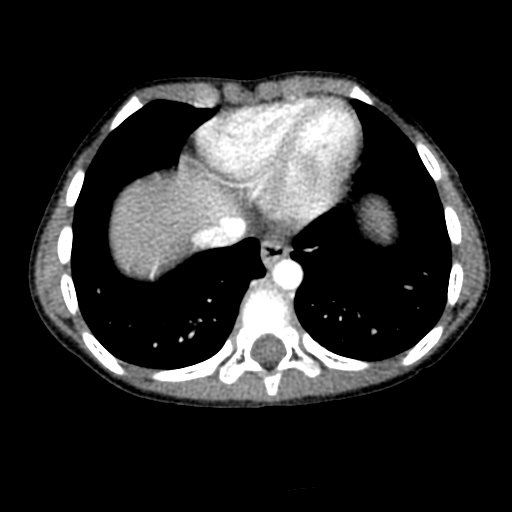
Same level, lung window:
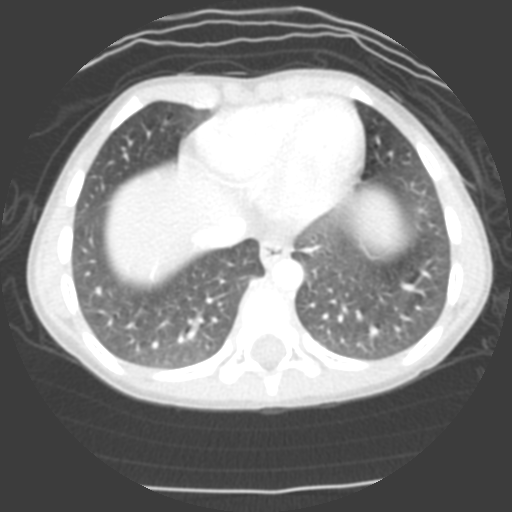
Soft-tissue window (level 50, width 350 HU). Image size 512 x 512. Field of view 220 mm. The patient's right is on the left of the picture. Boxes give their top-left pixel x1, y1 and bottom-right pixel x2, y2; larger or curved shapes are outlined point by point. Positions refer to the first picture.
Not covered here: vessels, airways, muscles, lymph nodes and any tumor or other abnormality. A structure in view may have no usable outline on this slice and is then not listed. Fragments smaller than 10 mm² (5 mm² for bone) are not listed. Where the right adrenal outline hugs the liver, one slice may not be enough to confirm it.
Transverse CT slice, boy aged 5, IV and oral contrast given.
Outlined structures:
- Spinal canal: x1=251 y1=336 x2=284 y2=366
- Right lung: outline [155, 101, 181, 103, 205, 110, 208, 114, 182, 140, 173, 161, 128, 180, 112, 196, 105, 219, 104, 241, 113, 271, 124, 282, 149, 287, 160, 283, 197, 256, 230, 248, 249, 239, 257, 243, 263, 267, 263, 273, 247, 283, 231, 328, 220, 347, 203, 359, 177, 366, 145, 365, 111, 352, 84, 317, 72, 263, 76, 205, 93, 160, 115, 129]; 42.8 cm²
- Left lung: outline [356, 102, 382, 114, 414, 148, 434, 186, 449, 244, 445, 300, 437, 319, 411, 345, 378, 358, 350, 356, 330, 349, 302, 324, 295, 303, 297, 292, 306, 278, 306, 270, 293, 254, 297, 251, 311, 254, 318, 250, 319, 237, 327, 231, 342, 229, 370, 257, 392, 254, 407, 240, 406, 223, 394, 199, 380, 188, 362, 185, 360, 175, 364, 164, 365, 137]; 39.0 cm²
- Heart: outline [304, 97, 332, 97, 346, 102, 359, 123, 361, 149, 353, 178, 339, 199, 305, 224, 290, 227, 267, 220, 239, 185, 203, 157, 196, 147, 195, 134, 200, 126, 224, 112]; 28.3 cm²
- Esophagus: x1=262 y1=241 x2=289 y2=262
- Liver: outline [183, 156, 212, 173, 233, 191, 246, 215, 248, 232, 233, 244, 206, 247, 191, 253, 154, 280, 129, 277, 116, 264, 110, 247, 114, 202, 132, 182, 151, 173, 175, 169]; x1=355 y1=192 x2=397 y2=245; 24.1 cm²
- Bones: x1=57 y1=227 x2=71 y2=263; x1=61 y1=275 x2=77 y2=313; x1=66 y1=172 x2=83 y2=205; outline [85, 332, 91, 335, 115, 359, 122, 370, 121, 373, 112, 371, 93, 354, 84, 341, 83, 335]; x1=112 y1=97 x2=141 y2=128; outline [228, 340, 230, 341, 232, 346, 231, 351, 218, 363, 211, 373, 201, 377, 180, 381, 160, 380, 154, 377, 156, 374, 160, 372, 185, 368, 203, 362, 220, 351]; outline [258, 290, 272, 291, 275, 292, 275, 296, 280, 295, 286, 306, 287, 312, 284, 317, 287, 325, 298, 335, 299, 349, 311, 360, 311, 366, 319, 371, 314, 376, 310, 376, 297, 367, 284, 369, 276, 391, 272, 395, 268, 393, 265, 382, 253, 370, 244, 370, 231, 383, 220, 379, 221, 368, 237, 351, 236, 338, 243, 327, 244, 308, 251, 294] with a hole [264, 332, 275, 333, 286, 346, 287, 353, 274, 371, 263, 370, 249, 356, 252, 342]; outline [304, 334, 307, 334, 316, 343, 329, 352, 345, 358, 357, 360, 366, 365, 361, 369, 356, 370, 344, 370, 330, 367, 317, 356, 307, 350, 303, 343]; x1=350 y1=87 x2=370 y2=103; outline [437, 327, 441, 328, 441, 333, 437, 341, 422, 356, 411, 363, 405, 364, 403, 362, 408, 354, 427, 334]; x1=418 y1=144 x2=440 y2=179; x1=445 y1=207 x2=461 y2=243; x1=448 y1=264 x2=462 y2=303
- Skin surface: outline [298, 70, 332, 71, 360, 80, 412, 119, 447, 158, 475, 209, 489, 253, 489, 284, 479, 311, 459, 339, 436, 362, 396, 385, 348, 399, 294, 406, 209, 408, 150, 400, 113, 385, 53, 336, 40, 318, 30, 292, 29, 260, 34, 237, 68, 163, 108, 110, 138, 86, 182, 76, 254, 78]